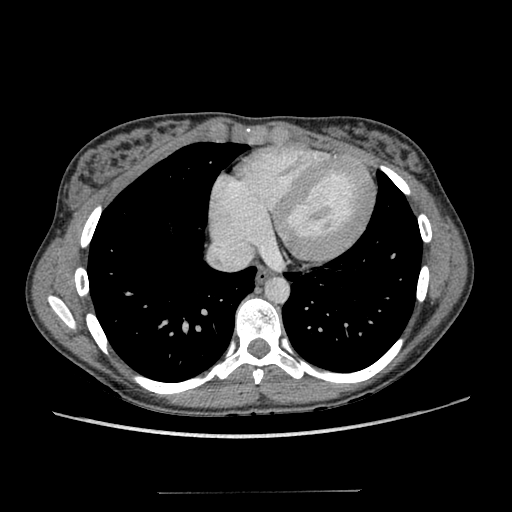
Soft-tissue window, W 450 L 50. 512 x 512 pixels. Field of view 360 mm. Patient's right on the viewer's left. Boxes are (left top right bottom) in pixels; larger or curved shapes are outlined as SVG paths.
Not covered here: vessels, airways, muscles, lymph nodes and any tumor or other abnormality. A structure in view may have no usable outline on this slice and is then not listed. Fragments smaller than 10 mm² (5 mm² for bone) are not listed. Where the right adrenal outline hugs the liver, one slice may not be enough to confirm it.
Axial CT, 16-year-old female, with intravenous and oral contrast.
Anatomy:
- Right breast: outline M182 113H215L217 116L160 146L97 191L71 214L55 218L64 173L76 154L90 141L127 122Z
- Right lung: outline M199 143L238 144L243 147L219 171L209 189L205 222L197 227L201 237V259L211 269L229 275L249 270L253 273V282L233 310L231 335L221 353L197 373L175 380L160 379L133 367L109 339L98 318L90 288V250L102 214L125 189L177 151Z with a hole M168 213L180 223L181 230L177 236L171 235L165 225L164 218Z with a hole M203 307L208 310L207 316L199 312Z with a hole M165 318L169 323L158 330L156 325Z with a hole M183 318L191 325L187 334L180 328Z with a hole M195 323L202 326L198 333L192 327Z
- Heart: outline M285 143L350 154L365 165L376 187L375 202L365 228L343 252L307 269L286 272L248 265L238 271H223L211 267L203 255L209 237L208 203L218 176L253 148Z
- Vertebral canal: outline M256 338H262L265 340L270 346V351L262 356H255L249 353L247 351L248 345L252 340Z
- Esophagus: (257 270 267 283)
- Left lung: outline M379 174L385 175L403 195L417 223L421 254L413 304L403 329L381 355L359 369L336 371L307 360L296 350L284 325L282 311L291 294L293 276L305 277L318 270H326L365 232L376 205Z
- Left breast: outline M295 116H352L374 120L398 130L416 144L428 159L442 191L441 206L436 204L415 177L401 167L361 147L315 131L295 120Z
- Bone: outline M50 296L59 299L65 305L73 319V327L67 325L53 309L48 300Z; outline M79 268L84 270L87 275L88 290L83 295H80L78 293L74 279L76 270Z; outline M98 207L100 209V214L97 223L95 225L90 240L86 245L83 246L80 242L81 233L89 216Z; outline M88 314H91L95 317L105 335L107 352L106 353L98 345L87 326L86 317Z; outline M255 298L269 303L278 315V347L298 364L304 362L317 373L358 372L376 362L399 340L401 345L382 369L359 382H330L305 371L301 377L295 378L275 364L244 363L224 378L215 374L194 388L172 394H159L138 383V377L163 383L204 379L215 366L229 357L227 354L232 344V354L238 350L240 337L236 329L237 313L246 301Z with a hole M257 337L263 338L270 346V351L261 359L254 357L246 349L250 341Z; (252 369 263 383); (282 339 289 350); outline M382 166L389 168L396 173L407 184L409 188V193H405L402 191L382 170Z; outline M425 266L428 269L429 274L428 285L425 297L422 300H420L417 297L418 279L422 268Z; outline M422 214L427 218L430 223L431 238L428 241H425L420 233L418 218Z
- Body surface (skin): outline M185 112H225L251 117L367 118L400 131L422 150L469 241L473 279L468 297L454 321L411 370L376 392L336 407L298 413L195 417L162 413L130 403L79 368L46 340L28 310L26 280L52 223L58 190L69 163L83 146L115 126L148 116Z